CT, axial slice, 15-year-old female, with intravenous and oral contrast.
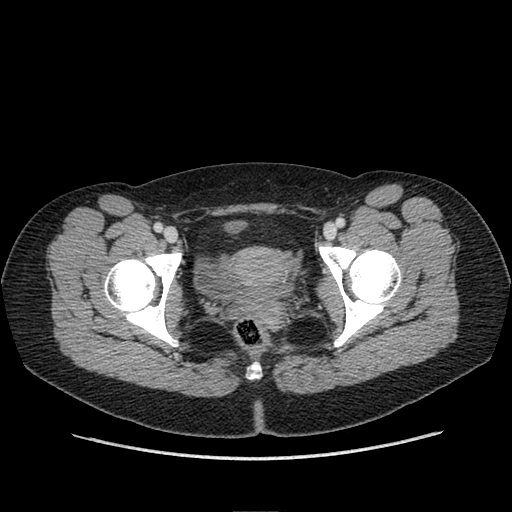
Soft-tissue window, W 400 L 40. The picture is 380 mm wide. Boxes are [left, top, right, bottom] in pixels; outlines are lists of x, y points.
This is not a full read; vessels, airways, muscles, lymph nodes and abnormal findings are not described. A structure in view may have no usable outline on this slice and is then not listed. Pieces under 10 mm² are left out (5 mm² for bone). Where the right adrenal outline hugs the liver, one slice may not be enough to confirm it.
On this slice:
Right femoral head: outline 124,260 134,260 143,264 153,276 153,295 145,306 137,310 119,309 109,301 106,295 105,280 109,272 116,264. Uterus and cervix at outline 256,246 277,247 290,252 295,258 295,269 293,273 266,285 252,285 233,276 230,271 230,261 232,257 245,248. Rectum: outline 246,316 252,316 258,319 265,329 266,340 259,349 245,349 239,344 236,338 236,324. The left femoral head is at outline 371,250 381,250 389,254 394,260 400,274 399,284 395,293 388,299 378,303 366,301 354,293 352,290 353,282 350,276 350,268 354,261 363,253. The other bones are at outline 173,253 179,253 181,256 166,296 164,323 167,332 176,341 173,342 177,344 174,346 151,334 142,327 130,322 126,317 131,311 140,310 147,305 153,307 157,306 162,297 162,277 155,272 145,259 153,255; outline 254,352 258,352 260,354 258,363 261,368 261,377 258,379 250,378 250,375 253,371 250,366 254,363 251,358 251,355; outline 321,246 345,247 352,249 356,254 355,256 348,266 341,270 342,287 345,294 353,302 360,298 371,304 380,303 383,306 383,309 378,314 338,346 334,343 345,327 346,306 337,282 321,256 319,250. Outer skin contour at outline 239,162 297,164 350,176 377,170 406,172 438,180 459,192 488,226 510,272 509,297 487,359 430,395 368,423 319,435 254,435 241,439 192,437 143,427 91,407 32,373 18,349 1,292 1,270 16,238 31,217 58,196 85,186 105,182 142,184 186,170.